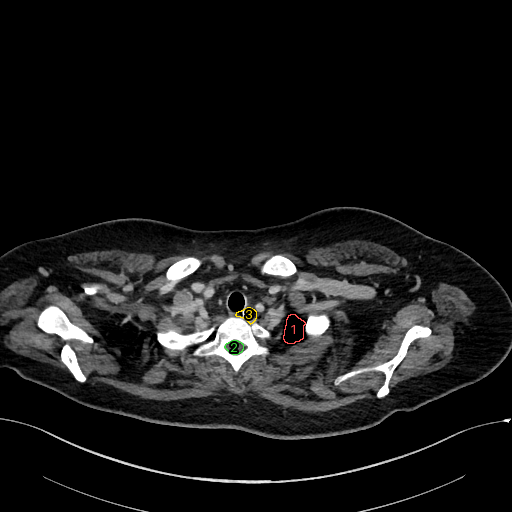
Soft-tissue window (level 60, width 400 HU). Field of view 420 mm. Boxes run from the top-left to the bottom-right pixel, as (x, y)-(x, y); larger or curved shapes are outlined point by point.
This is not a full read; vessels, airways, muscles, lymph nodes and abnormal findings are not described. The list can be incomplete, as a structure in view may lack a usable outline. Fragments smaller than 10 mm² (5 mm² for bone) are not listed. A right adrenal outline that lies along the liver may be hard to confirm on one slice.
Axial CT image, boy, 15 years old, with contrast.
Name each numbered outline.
1: left lung
2: spinal canal
3: esophagus
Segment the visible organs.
Spinal canal: (224, 340)-(243, 354)
Left lung: (283, 314)-(305, 343)
Esophagus: outline (247, 307) (250, 307) (256, 311) (256, 318) (250, 324) (244, 318) (235, 315) (236, 312)
Bones: outline (52, 306) (58, 308) (73, 325) (82, 330) (92, 341) (85, 342) (77, 338) (65, 339) (57, 333) (47, 332) (42, 329) (38, 324) (40, 315) (46, 309); outline (66, 345) (75, 354) (77, 364) (85, 378) (83, 381) (78, 380) (61, 359) (62, 349); outline (212, 328) (212, 331) (205, 339) (202, 341) (193, 341) (181, 349) (169, 348) (163, 345) (158, 339) (159, 333) (167, 333) (170, 331) (174, 331) (180, 335) (186, 336) (197, 332) (203, 332); (166, 258)-(199, 280); outline (229, 318) (240, 318) (250, 327) (256, 324) (268, 333) (268, 335) (264, 337) (260, 337) (258, 335) (253, 337) (256, 343) (265, 349) (265, 352) (250, 356) (237, 370) (220, 355) (196, 355) (194, 353) (201, 346) (212, 342) (216, 337) (219, 327) with a hole (231, 339) (238, 339) (248, 347) (239, 355) (232, 355) (224, 349) (224, 345); (263, 255)-(295, 276); (306, 316)-(328, 334); outline (414, 326) (421, 326) (423, 328) (427, 327) (431, 332) (426, 337) (417, 337) (410, 342) (406, 354) (392, 371) (387, 385) (388, 391) (386, 394) (379, 397) (377, 394) (386, 381) (386, 374) (378, 369) (355, 373) (345, 378) (338, 384) (335, 383) (337, 378) (340, 376) (344, 376) (350, 372) (362, 368) (370, 368) (374, 366) (377, 367) (393, 359) (397, 355) (406, 333)
Skin surface: outline (338, 206) (364, 208) (394, 218) (460, 250) (480, 264) (510, 295) (510, 354) (478, 381) (416, 409) (400, 411) (360, 431) (313, 439) (275, 439) (239, 429) (200, 429) (152, 423) (77, 403) (0, 366) (0, 255) (17, 246) (122, 218) (158, 220) (197, 231) (253, 230) (285, 224)